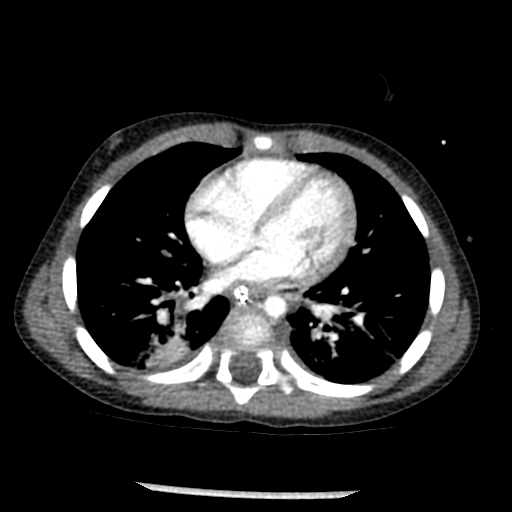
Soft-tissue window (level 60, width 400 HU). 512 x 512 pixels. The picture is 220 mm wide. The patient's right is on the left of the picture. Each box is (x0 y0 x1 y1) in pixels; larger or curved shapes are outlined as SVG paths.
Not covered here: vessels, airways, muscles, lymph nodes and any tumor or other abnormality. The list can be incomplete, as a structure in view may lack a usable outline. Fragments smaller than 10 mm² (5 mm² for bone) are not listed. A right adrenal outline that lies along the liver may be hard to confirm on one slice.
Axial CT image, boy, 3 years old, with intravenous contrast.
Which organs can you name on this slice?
Right lung, heart, esophagus, spinal canal and left lung.
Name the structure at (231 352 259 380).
Spinal canal.
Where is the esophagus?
At (228 280 259 304).
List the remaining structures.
- Right lung: outline M190 142L237 151L236 155L204 174L187 196L183 206L185 237H179L173 231L165 232L181 247L193 250L199 258L201 272L196 283L175 279L168 287L161 286L150 275H139L130 282L119 283L128 288L134 284L142 286L152 308L134 315L126 324L153 319V324L141 332L146 340L125 363H121L98 344L82 314L78 297L80 239L110 191L128 173L143 162Z with a hole M160 247H165L175 256L165 259L158 251Z; outline M218 297L224 298L227 301V312L212 334L201 343L194 346L192 340L189 337V331L190 327H193L197 320L194 316H191L193 314H197L199 316L204 311L205 308L215 298Z
- Heart: outline M258 157L286 158L321 167L342 179L352 194L355 228L349 247L330 272L311 284L280 287L233 275L208 262L190 240L185 212L192 194L223 168Z
- Left lung: (297 311 310 324); outline M306 154H340L373 171L393 189L419 232L427 252L429 287L423 317L405 348L391 344L392 338L378 318L369 309L361 307L362 301L348 303L350 288L347 285L339 290L342 298L336 302L322 301L309 294L343 264L358 244V208L347 180L330 167L303 159Z; (360 333 373 345); (366 316 385 342)
- Bones: (62 258 76 309); outline M79 327L83 328L87 332L105 355L112 369V372H109L100 367L85 352L77 338V328Z; (80 186 109 226); outline M206 345L211 350V361L207 368L194 380L165 384L153 382L147 378L148 376L168 372L186 365L192 361Z; outline M225 350H229L232 352L228 362V371L231 376L229 384L231 386L237 388L258 387L260 385L258 383V378L262 371V359L258 355V352L261 350H270L272 353V362L274 368L281 376L286 378L284 382L291 388V390L287 393L283 389L282 381L280 379L274 383L260 386L246 402L238 403L230 388L216 377L220 366L221 356Z; (254 137 271 149); outline M284 350L304 371L317 378L336 384L370 386L371 388L362 394L352 397L325 396L309 390H305L298 385L296 379L282 365L281 355Z; outline M424 331H428L430 333V339L427 347L419 358L407 370L400 372L401 361L404 354L414 340Z; (403 196 428 236); (430 269 444 313)
- Skin surface: outline M177 112H209L268 123L307 122L344 126L368 134L404 156L430 185L459 234L477 289L480 310L478 335L469 359L458 374L427 399L384 419L343 427L273 428L129 413L92 399L44 365L22 341L14 319L18 288L40 241L78 172L103 141L133 123Z